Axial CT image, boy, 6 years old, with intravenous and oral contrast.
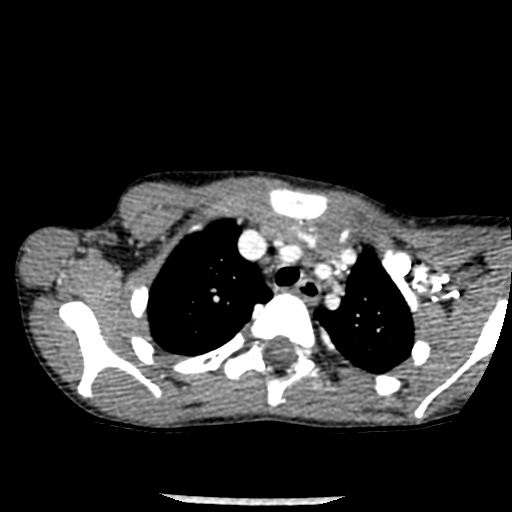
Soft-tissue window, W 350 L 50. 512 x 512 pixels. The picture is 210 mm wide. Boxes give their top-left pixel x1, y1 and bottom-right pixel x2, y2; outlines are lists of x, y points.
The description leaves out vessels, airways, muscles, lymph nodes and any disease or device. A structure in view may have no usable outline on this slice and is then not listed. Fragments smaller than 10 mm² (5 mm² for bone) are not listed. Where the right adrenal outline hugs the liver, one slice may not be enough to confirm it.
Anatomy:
Spinal canal: x1=264 y1=338 x2=296 y2=368
Right lung: outline [221, 219, 230, 219, 238, 226, 237, 250, 255, 266, 270, 296, 257, 302, 244, 325, 218, 347, 193, 355, 168, 351, 157, 343, 150, 329, 147, 310, 151, 287, 166, 260, 185, 237]
Left lung: outline [367, 251, 375, 257, 400, 294, 411, 321, 411, 346, 406, 356, 377, 371, 362, 367, 347, 357, 319, 319, 322, 311, 334, 312, 340, 308, 352, 271]
Thymus: outline [267, 217, 277, 217, 319, 227, 333, 235, 334, 243, 329, 248, 323, 248, 313, 242, 303, 242, 286, 237, 265, 236, 260, 231, 259, 226, 261, 222]
Esophagus: x1=295 y1=278 x2=321 y2=302
Skeleton: outline [70, 302, 81, 302, 90, 309, 106, 346, 157, 386, 160, 391, 159, 396, 157, 397, 134, 375, 114, 366, 106, 366, 96, 374, 90, 384, 91, 395, 85, 396, 79, 392, 78, 387, 84, 371, 84, 358, 76, 332, 59, 315, 60, 308]; x1=131 y1=287 x2=147 y2=316; x1=131 y1=337 x2=153 y2=364; outline [238, 334, 240, 334, 243, 339, 241, 346, 225, 357, 215, 369, 210, 369, 197, 373, 183, 373, 175, 369, 175, 366, 180, 362, 216, 350, 232, 340]; outline [254, 345, 261, 349, 260, 353, 264, 363, 264, 369, 262, 371, 259, 371, 251, 368, 244, 371, 237, 378, 228, 377, 224, 368, 226, 363, 231, 359, 234, 359, 247, 353]; x1=252 y1=294 x2=313 y2=347; outline [298, 350, 302, 352, 306, 359, 313, 363, 313, 367, 307, 374, 294, 380, 284, 388, 281, 394, 281, 399, 283, 401, 280, 401, 275, 405, 272, 405, 268, 401, 268, 384, 274, 380, 280, 382, 286, 381, 296, 373, 295, 365, 299, 361, 300, 357, 297, 352]; x1=270 y1=190 x2=325 y2=218; x1=323 y1=335 x2=332 y2=347; x1=376 y1=375 x2=399 y2=395; outline [384, 263, 388, 266, 391, 266, 393, 264, 396, 267, 397, 272, 403, 277, 403, 280, 415, 296, 417, 306, 414, 310, 412, 309, 401, 290, 387, 271, 384, 266]; x1=412 y1=341 x2=429 y2=365; outline [500, 300, 506, 300, 506, 303, 504, 313, 502, 315, 502, 321, 498, 329, 498, 335, 496, 337, 496, 341, 492, 350, 475, 361, 447, 387, 435, 395, 425, 407, 422, 415, 420, 417, 417, 417, 415, 412, 422, 402, 432, 392, 449, 379, 469, 359, 485, 323]
Outer skin contour: outline [201, 169, 250, 169, 304, 176, 353, 188, 410, 212, 484, 214, 510, 222, 510, 308, 485, 368, 465, 401, 450, 415, 410, 430, 329, 429, 255, 423, 145, 432, 100, 419, 70, 400, 38, 362, 24, 331, 15, 284, 15, 264, 21, 246, 42, 228, 86, 226, 100, 221, 124, 191, 144, 176, 170, 170]